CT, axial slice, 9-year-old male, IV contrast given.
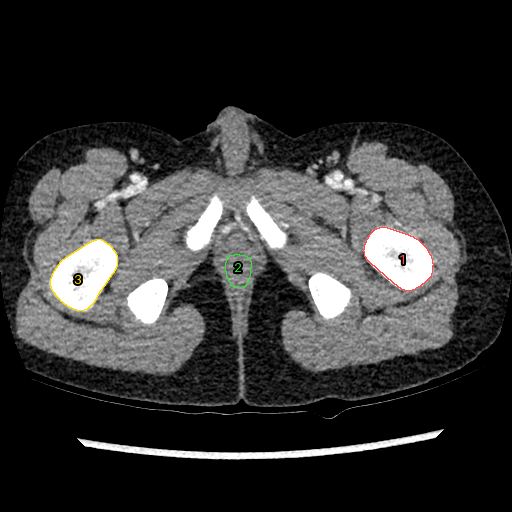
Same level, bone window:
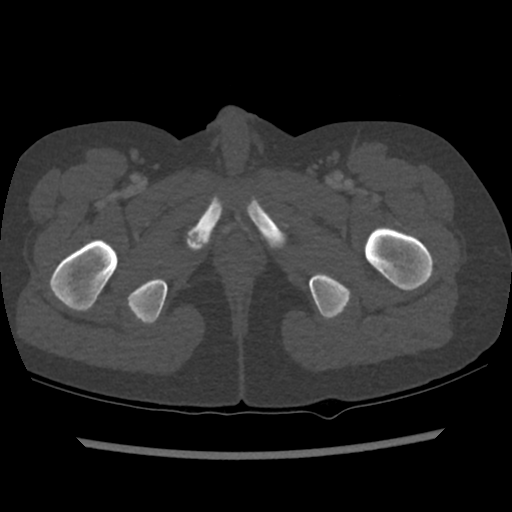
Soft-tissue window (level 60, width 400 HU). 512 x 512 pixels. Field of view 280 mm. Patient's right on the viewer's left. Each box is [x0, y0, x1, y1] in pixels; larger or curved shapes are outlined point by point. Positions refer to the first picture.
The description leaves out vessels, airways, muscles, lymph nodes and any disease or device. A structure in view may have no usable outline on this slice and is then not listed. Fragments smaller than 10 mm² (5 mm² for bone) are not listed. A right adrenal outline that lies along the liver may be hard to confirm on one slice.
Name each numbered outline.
1: left proximal femur
2: rectum
3: right proximal femur
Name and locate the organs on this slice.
Rectum: [225, 254, 251, 287]
Prostate: [225, 232, 249, 253]
Right proximal femur: outline 96,239 101,239 112,247 117,255 117,266 94,302 87,309 76,310 64,304 55,295 50,286 50,278 62,259
Left proximal femur: outline 379,227 387,227 413,236 427,248 432,258 432,273 420,286 412,290 401,289 366,259 363,251 366,239 374,229
Other bones: [127, 278, 167, 323]; outline 214,196 216,196 222,203 221,215 211,232 209,241 201,248 193,250 188,246 186,242 187,232 197,223; outline 252,197 258,201 262,208 285,234 285,242 281,247 271,247 267,241 262,237 258,228 248,215 246,207 251,201; [308, 273, 350, 318]
Outer skin contour: outline 228,108 249,112 292,134 344,122 396,122 427,130 452,146 475,173 510,233 510,299 490,345 458,371 412,389 361,401 327,400 289,408 245,405 179,407 145,403 77,389 32,371 18,349 1,299 0,272 1,213 14,173 25,152 40,139 59,130 100,122 137,122 186,136 199,131